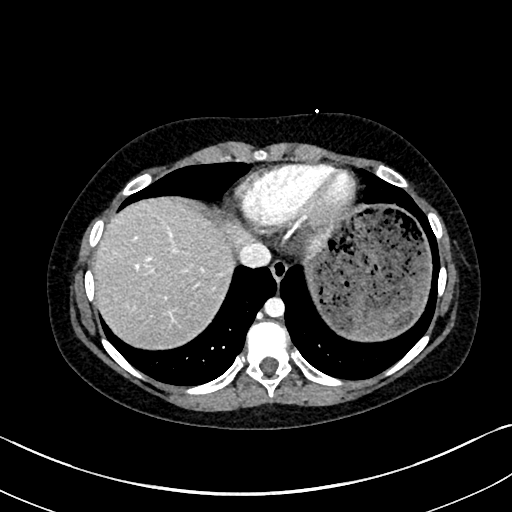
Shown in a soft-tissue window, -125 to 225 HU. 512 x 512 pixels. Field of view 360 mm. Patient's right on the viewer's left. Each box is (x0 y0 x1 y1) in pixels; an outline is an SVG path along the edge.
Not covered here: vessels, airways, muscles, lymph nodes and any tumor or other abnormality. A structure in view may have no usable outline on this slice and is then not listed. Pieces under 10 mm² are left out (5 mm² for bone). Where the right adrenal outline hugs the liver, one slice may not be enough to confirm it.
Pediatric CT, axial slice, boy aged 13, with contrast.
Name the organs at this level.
Liver, right lung, heart, spinal canal, esophagus, left lung and stomach.
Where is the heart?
Outline M298 163L327 164L351 173L356 181V194L351 205L329 226L313 233L271 236L252 229L232 197L234 190L259 170Z.
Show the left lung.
Outline M363 171L400 188L423 213L434 236L438 270L435 306L422 335L378 373L348 379L321 371L294 344L286 325V304L280 293V284L286 273L298 267L319 319L336 336L360 344L387 342L412 328L426 311L434 275L432 247L419 219L394 201L366 202Z.
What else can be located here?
- Liver: outline M158 197H181L212 204L243 224L259 242L240 249L221 303L196 336L172 348L143 349L122 339L104 320L96 300L95 268L100 243L113 218L134 202Z; outline M328 228L330 229L318 252L308 265H304L301 262V258L309 240L313 236L320 234Z
- Right lung: outline M239 265L268 268L277 290L256 314L241 352L214 379L194 386L162 383L135 368L107 339L103 324L137 348L162 350L188 342L214 317L226 295L234 269Z; outline M229 161L243 162L249 166V170L216 204H208L181 196H160L122 206L127 197L172 170L198 163Z
- Spinal canal: (260 358 277 374)
- Esophagus: (272 259 286 277)
- Stomach: outline M382 203L403 208L423 229L431 260L429 290L420 316L405 331L383 340L357 341L336 332L322 317L312 297L309 273L331 229L342 217L359 206Z
- Bones: (84 272 94 299); (90 221 103 245); outline M103 340L108 342L139 374L140 377L132 374L123 368L107 352L102 343Z; outline M145 174H147L150 177V181L145 186L129 194H125L123 192L129 183Z; outline M237 357L240 359L243 358L241 362L242 365L235 373L233 378L223 387L205 394H194L188 392V390L192 388L206 384L218 378L234 363Z; outline M261 322H272L284 331V349L288 356L287 362L291 368L275 386L271 396L268 393V389L247 372L250 365L247 358L249 351L248 335L251 328Z with a hole M266 356L274 357L279 363L276 370L279 376L274 380H263L261 378L262 372L259 368V364Z; (254 151 266 159); outline M296 351L312 367L321 373L339 381V384L325 385L309 379L291 356L292 353Z; outline M380 166L388 168L399 175L404 180L405 185H396L378 175L377 171Z; outline M425 336L428 339L424 347L407 363L389 374L388 372Z; outline M430 214H434L441 225L442 233L439 237L434 233L430 224L428 218Z; (438 268 446 294)
- Skin surface: outline M312 112L351 114L389 128L425 157L453 194L473 240L481 286L475 333L461 365L448 377L373 409L333 421L287 429H221L167 421L117 403L88 384L65 360L54 338L46 276L62 222L91 178L127 143L170 122L208 116L268 118Z